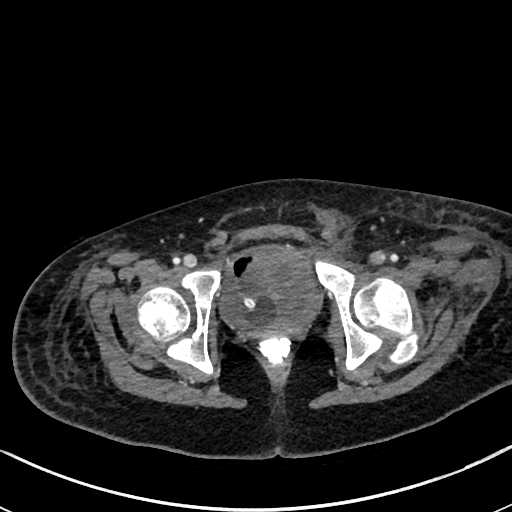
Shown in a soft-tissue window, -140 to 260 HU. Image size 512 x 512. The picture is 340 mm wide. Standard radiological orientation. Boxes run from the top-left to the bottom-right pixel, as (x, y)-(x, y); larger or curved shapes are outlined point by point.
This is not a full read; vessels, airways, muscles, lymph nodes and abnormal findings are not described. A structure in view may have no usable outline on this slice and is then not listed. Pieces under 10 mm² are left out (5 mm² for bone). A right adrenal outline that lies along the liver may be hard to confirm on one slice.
CT, axial slice, 13 y, male, contrast given.
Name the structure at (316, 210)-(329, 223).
Gonad (testis).
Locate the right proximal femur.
At (138, 287)-(189, 340).
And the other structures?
- Urinary bladder: outline (266, 243) (286, 244) (299, 249) (313, 267) (318, 306) (313, 322) (304, 332) (275, 329) (240, 331) (230, 327) (220, 315) (226, 262) (242, 250) with a hole (280, 262) (288, 263) (297, 273) (293, 284) (286, 288) (272, 286) (264, 278) (267, 270)
- Rectum: (258, 337)-(291, 373)
- Left femoral head: outline (377, 278) (386, 278) (400, 285) (409, 301) (413, 332) (418, 336) (417, 350) (409, 359) (400, 364) (391, 361) (389, 356) (404, 338) (403, 336) (381, 324) (370, 326) (363, 324) (358, 319) (354, 309) (354, 300) (357, 293)
- Other bones: (135, 299)-(139, 303); outline (212, 270) (219, 273) (219, 284) (213, 293) (209, 307) (207, 355) (212, 371) (206, 373) (185, 361) (175, 359) (168, 354) (168, 349) (173, 344) (190, 338) (197, 328) (196, 301) (193, 292) (183, 285) (182, 281) (184, 277) (193, 272); outline (318, 262) (332, 264) (352, 275) (353, 284) (349, 297) (350, 317) (356, 325) (364, 331) (373, 334) (381, 341) (379, 347) (353, 369) (349, 369) (346, 366) (346, 336) (338, 303) (334, 294) (318, 278) (316, 272) (316, 264)
- Skin surface: outline (282, 178) (313, 178) (410, 190) (510, 212) (510, 387) (420, 431) (377, 445) (308, 459) (217, 461) (125, 445) (57, 421) (31, 402) (14, 371) (14, 322) (31, 284) (71, 241) (223, 189)